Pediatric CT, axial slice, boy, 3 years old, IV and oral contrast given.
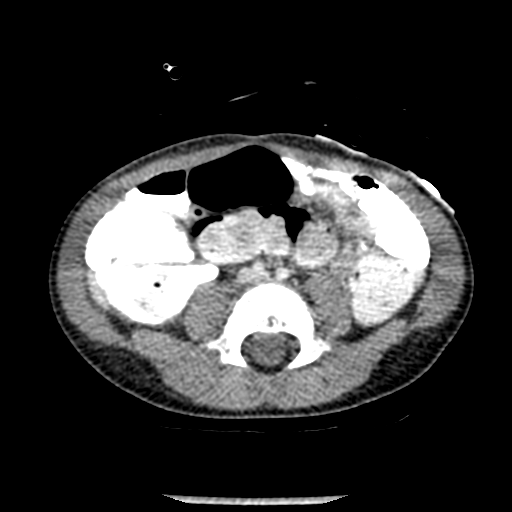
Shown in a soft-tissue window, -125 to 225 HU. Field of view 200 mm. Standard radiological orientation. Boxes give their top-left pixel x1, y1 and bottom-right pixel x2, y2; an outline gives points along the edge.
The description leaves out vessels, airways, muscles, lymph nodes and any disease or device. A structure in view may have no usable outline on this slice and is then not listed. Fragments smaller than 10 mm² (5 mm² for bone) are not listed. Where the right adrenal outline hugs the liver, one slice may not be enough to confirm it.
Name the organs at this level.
Liver, small bowel and large bowel.
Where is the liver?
At x1=86 y1=269 x2=109 y2=310.
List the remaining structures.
Small bowel: outline [283, 155, 331, 170, 367, 172, 393, 191, 415, 213, 429, 240, 431, 265, 421, 288, 416, 291, 417, 270, 412, 262, 379, 251, 359, 254, 349, 266, 345, 285, 342, 284, 328, 267, 342, 245, 339, 227, 330, 216, 320, 214, 310, 203, 292, 200, 297, 182]
Large bowel: outline [249, 143, 261, 144, 280, 155, 295, 181, 291, 202, 308, 205, 319, 216, 334, 222, 340, 236, 337, 252, 317, 269, 301, 268, 285, 257, 269, 255, 256, 256, 241, 264, 217, 264, 218, 276, 200, 283, 174, 320, 158, 327, 134, 323, 108, 301, 94, 270, 86, 262, 86, 242, 95, 223, 123, 193, 144, 178, 163, 170, 188, 169, 193, 164]; outline [369, 253, 382, 254, 412, 264, 416, 273, 415, 285, 411, 298, 394, 315, 379, 325, 360, 327, 351, 315, 349, 274, 354, 261]
Bone: outline [270, 283, 282, 285, 299, 296, 313, 322, 313, 339, 321, 340, 329, 348, 309, 363, 290, 368, 288, 366, 301, 350, 299, 339, 286, 331, 254, 331, 247, 334, 240, 344, 240, 354, 245, 366, 224, 363, 220, 358, 220, 350, 207, 345, 218, 340, 223, 334, 236, 302, 246, 292, 260, 284]
Body surface (skin): outline [208, 134, 246, 139, 280, 134, 322, 136, 406, 169, 438, 191, 453, 211, 465, 237, 472, 262, 473, 290, 461, 326, 422, 375, 389, 395, 338, 413, 298, 419, 221, 421, 179, 415, 150, 405, 112, 384, 81, 357, 63, 333, 49, 294, 50, 258, 64, 219, 92, 186, 114, 170, 176, 142]